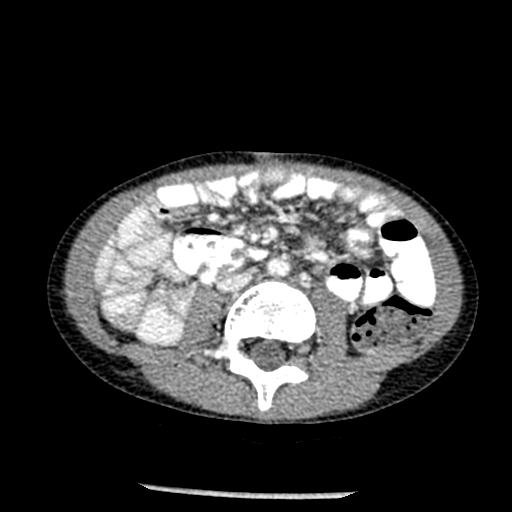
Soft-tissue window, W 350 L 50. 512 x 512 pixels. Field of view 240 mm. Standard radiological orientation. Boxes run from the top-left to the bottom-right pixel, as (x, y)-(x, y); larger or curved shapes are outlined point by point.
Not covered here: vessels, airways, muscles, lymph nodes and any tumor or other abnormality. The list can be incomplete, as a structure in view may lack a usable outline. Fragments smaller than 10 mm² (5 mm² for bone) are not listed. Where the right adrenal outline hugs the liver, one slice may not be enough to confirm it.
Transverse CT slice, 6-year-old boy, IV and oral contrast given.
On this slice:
[{"structure": "liver", "location": ["(92, 233)-(115, 291)"]},
{"structure": "small intestine", "location": ["outline (277, 164) (363, 184) (394, 199) (360, 213) (354, 204) (342, 203) (337, 198) (314, 201) (301, 195) (275, 201) (270, 198) (274, 189) (265, 186) (260, 191) (259, 203) (255, 205) (238, 194) (232, 208) (188, 206) (182, 215) (168, 217) (162, 223) (172, 231) (169, 247) (173, 264) (198, 286) (179, 342) (172, 346) (150, 345) (104, 320) (98, 294) (108, 285) (114, 269) (116, 230) (122, 219) (147, 194) (169, 184) (224, 178)"]},
{"structure": "large intestine", "location": ["outline (193, 224) (222, 228) (254, 247) (271, 248) (271, 251) (255, 261) (233, 269) (208, 287) (184, 272) (173, 257) (173, 242) (177, 233)", "outline (392, 204) (413, 219) (425, 242) (436, 297) (432, 306) (416, 305) (431, 308) (434, 314) (429, 327) (416, 339) (363, 352) (352, 343) (351, 322) (357, 312) (373, 304) (351, 301) (338, 295) (329, 287) (325, 273) (332, 259) (347, 247) (348, 228) (352, 225) (373, 228) (366, 217)"]},
{"structure": "bones", "location": ["outline (270, 281) (284, 283) (300, 291) (311, 305) (315, 323) (313, 332) (299, 342) (260, 335) (238, 340) (238, 352) (261, 370) (269, 372) (293, 365) (307, 375) (300, 382) (280, 384) (271, 397) (270, 406) (261, 410) (258, 392) (252, 381) (233, 372) (227, 356) (217, 357) (215, 353) (228, 343) (225, 324) (230, 308) (246, 292)"]},
{"structure": "skin surface", "location": ["outline (226, 150) (306, 152) (359, 162) (402, 182) (446, 219) (473, 264) (478, 303) (475, 322) (464, 348) (438, 379) (411, 397) (362, 417) (315, 425) (262, 425) (199, 417) (136, 398) (100, 379) (72, 353) (54, 325) (47, 300) (50, 263) (68, 226) (96, 198) (134, 176) (188, 156)"]}]